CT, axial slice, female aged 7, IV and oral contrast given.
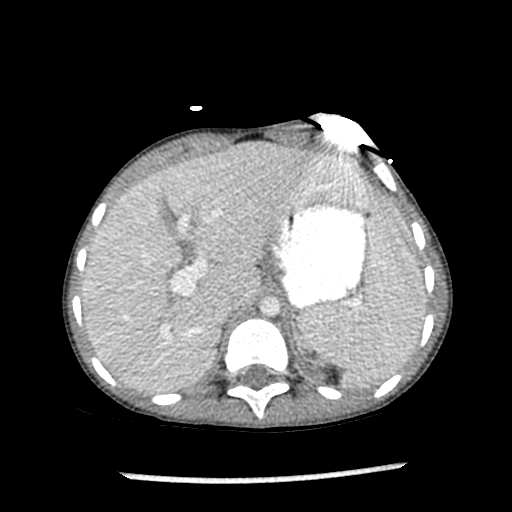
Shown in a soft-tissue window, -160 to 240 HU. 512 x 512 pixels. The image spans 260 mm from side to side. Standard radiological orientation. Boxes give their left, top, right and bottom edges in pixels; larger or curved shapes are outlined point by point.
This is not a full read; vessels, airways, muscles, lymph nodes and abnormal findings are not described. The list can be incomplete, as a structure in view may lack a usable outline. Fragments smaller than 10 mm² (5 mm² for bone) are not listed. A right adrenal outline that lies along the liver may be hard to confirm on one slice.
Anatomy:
- Vertebral canal: left=244, top=368, right=270, bottom=385
- Liver: outline (252, 140) (319, 152) (348, 162) (371, 178) (387, 202) (378, 209) (365, 210) (340, 200) (316, 199) (282, 212) (270, 226) (263, 242) (259, 284) (231, 305) (217, 354) (208, 370) (180, 389) (153, 396) (141, 395) (109, 372) (94, 352) (86, 331) (84, 277) (100, 226) (119, 198) (138, 181) (180, 162)
- Spleen: outline (385, 208) (398, 213) (411, 238) (425, 291) (425, 316) (415, 346) (392, 376) (373, 387) (348, 389) (342, 386) (338, 369) (309, 347) (298, 325) (298, 317) (307, 310) (329, 305) (345, 306) (356, 313) (365, 308) (369, 221) (375, 212)
- Stomach: outline (319, 201) (342, 203) (366, 214) (368, 241) (363, 280) (360, 289) (343, 300) (294, 311) (285, 302) (268, 269) (266, 242) (280, 216) (303, 204)
- Left adrenal: outline (290, 321) (293, 322) (295, 331) (303, 339) (307, 346) (305, 346) (301, 340) (299, 341) (301, 355) (298, 351) (294, 339)
- Left kidney: left=309, top=354, right=333, bottom=373
- Bone: left=72, top=296, right=81, bottom=324; left=77, top=248, right=86, bottom=270; left=92, top=203, right=105, bottom=225; left=92, top=358, right=115, bottom=385; left=152, top=393, right=180, bottom=405; left=225, top=319, right=287, bottom=372; outline (273, 383) (285, 383) (287, 384) (288, 388) (281, 393) (273, 395) (267, 401) (261, 417) (259, 417) (255, 413) (250, 404) (245, 399) (242, 397) (230, 395) (228, 393) (230, 389) (239, 385) (248, 387) (254, 391) (258, 391); left=318, top=386, right=340, bottom=399; left=374, top=163, right=395, bottom=190; left=375, top=375, right=400, bottom=397; left=412, top=222, right=424, bottom=249; left=421, top=314, right=433, bottom=345; left=424, top=266, right=434, bottom=292
- Body surface (skin): outline (325, 114) (345, 117) (364, 131) (415, 198) (445, 255) (452, 288) (451, 316) (443, 341) (424, 373) (385, 407) (359, 419) (319, 428) (239, 431) (182, 426) (130, 411) (106, 395) (84, 372) (70, 345) (63, 318) (62, 291) (68, 259) (78, 232) (107, 183) (137, 153) (178, 132) (201, 127) (254, 127)